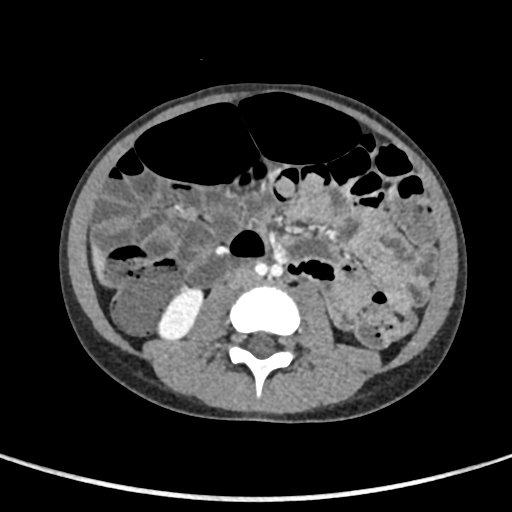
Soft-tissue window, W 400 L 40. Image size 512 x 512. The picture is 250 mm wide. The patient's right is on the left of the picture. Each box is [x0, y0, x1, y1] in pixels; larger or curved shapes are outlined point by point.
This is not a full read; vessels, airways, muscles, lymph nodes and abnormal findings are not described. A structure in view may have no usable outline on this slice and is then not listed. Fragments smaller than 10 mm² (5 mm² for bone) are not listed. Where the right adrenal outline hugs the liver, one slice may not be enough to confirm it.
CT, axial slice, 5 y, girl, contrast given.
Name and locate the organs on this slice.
Small intestine: outline 366,132 371,132 379,140 394,142 407,152 415,172 423,180 439,223 435,239 437,269 430,281 429,297 422,306 411,308 404,314 394,311 390,295 384,289 375,288 355,309 353,328 343,330 332,321 318,286 306,277 291,279 284,257 278,251 272,252 265,260 229,272 214,285 201,288 185,280 182,262 174,254 155,257 138,242 124,242 101,255 90,239 90,215 95,196 111,166 128,148 132,149 143,167 158,178 195,187 244,191 258,190 269,177 272,164 303,167 334,162 355,150
Liver: [92, 244, 100, 278]
Large intestine: outline 123,244 138,244 155,259 173,256 181,265 181,283 163,309 153,333 147,336 125,333 116,326 110,315 110,302 116,290 104,283 102,262 109,250; outline 266,91 304,96 351,114 362,127 359,143 347,153 324,163 291,165 268,161 268,175 242,189 197,186 160,177 141,162 134,150 136,137 162,120 203,104 233,102; outline 376,290 382,290 388,295 390,310 398,320 402,321 406,314 411,311 417,316 417,323 408,334 383,349 372,349 364,345 355,334 356,312 367,302 370,294
Right kidney: outline 189,289 198,289 202,294 201,304 192,325 181,337 177,339 170,340 163,338 158,332 158,326 165,309 176,296
Bones: outline 264,286 273,287 284,292 295,305 299,323 291,333 282,335 262,329 241,332 233,325 230,313 239,298 254,288; outline 233,347 237,347 248,351 259,360 264,360 279,352 288,352 291,354 292,358 286,366 274,368 266,375 263,380 260,394 258,395 256,391 256,379 250,367 245,362 234,363 231,360 230,349
Skin surface: outline 226,85 249,85 271,90 313,88 359,102 400,129 428,158 447,186 465,242 467,280 463,310 455,336 441,363 421,385 397,401 358,417 320,423 197,417 162,407 124,387 90,357 79,341 62,295 59,246 64,215 81,176 114,137 150,111 197,92